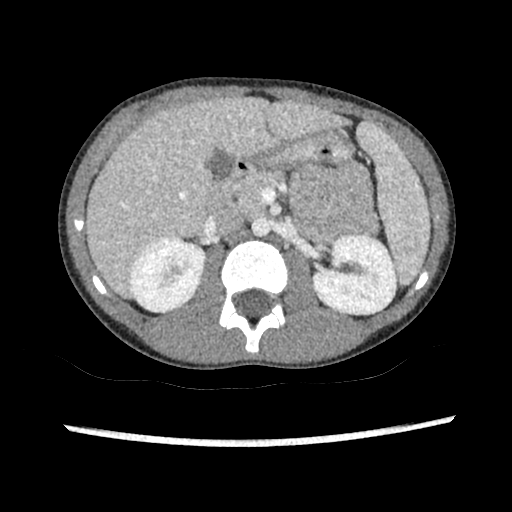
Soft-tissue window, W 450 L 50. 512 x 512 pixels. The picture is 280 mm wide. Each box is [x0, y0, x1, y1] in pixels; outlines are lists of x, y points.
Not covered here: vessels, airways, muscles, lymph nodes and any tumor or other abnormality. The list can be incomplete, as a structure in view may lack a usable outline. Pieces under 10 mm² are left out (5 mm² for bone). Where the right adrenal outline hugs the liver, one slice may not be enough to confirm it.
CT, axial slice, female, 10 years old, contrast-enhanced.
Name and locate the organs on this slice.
- Liver: outline 226,98 302,102 332,112 347,123 285,139 250,153 238,153 224,143 213,144 205,158 205,172 212,187 199,232 190,237 168,233 150,239 129,266 129,297 122,297 101,275 88,247 86,218 94,180 118,145 146,118 176,104
- Right kidney: outline 163,236 173,236 195,243 203,249 205,257 201,278 192,296 180,306 160,313 149,311 136,301 132,294 129,273 143,248
- Gallbladder: [206, 144, 236, 182]
- Duodenum: outline 246,154 247,156 245,160 252,170 252,172 244,176 235,185 228,199 215,208 209,210 209,204 214,184 220,184 228,180 236,170 238,157 240,155
- Spinal canal: [233, 288, 276, 316]
- Pancreas: outline 252,174 269,174 275,175 279,178 279,182 275,186 266,185 261,189 260,200 262,205 262,214 259,217 255,218 246,217 238,209 234,200 234,190 237,185 243,179
- Stomach: outline 331,128 340,128 347,134 356,149 352,157 329,162 307,160 279,170 259,171 252,168 248,163 250,154 293,138
- Small intestine: outline 352,161 363,165 369,174 378,233 346,231 327,244 308,239 298,230 290,209 290,170 306,163 334,166
- Left kidney: outline 344,234 364,234 375,238 384,245 391,259 396,277 395,294 385,307 375,312 353,314 338,311 326,305 313,289 312,275 315,272 360,272 360,267 350,261 344,261 339,266 331,264 333,243 337,237
- Spleen: outline 367,119 383,128 393,139 415,170 425,194 429,242 418,271 407,285 402,285 398,280 380,214 374,161 355,136 358,125
- Bones: [74, 220, 83, 230]; [92, 276, 106, 293]; outline 245,242 263,242 274,247 281,255 287,271 286,284 277,293 253,286 231,295 230,299 236,313 245,318 252,330 264,316 271,313 276,305 281,307 284,322 276,328 269,327 263,332 256,352 245,348 245,334 238,327 228,329 219,322 227,296 222,282 222,269 229,253; [415, 272, 427, 289]
- Skin surface: outline 208,76 298,80 335,88 394,112 413,125 430,143 450,185 455,236 441,283 425,307 404,328 362,353 320,367 287,369 242,365 191,369 158,361 132,348 110,331 87,306 64,265 58,233 60,197 76,154 98,123 124,100 162,84